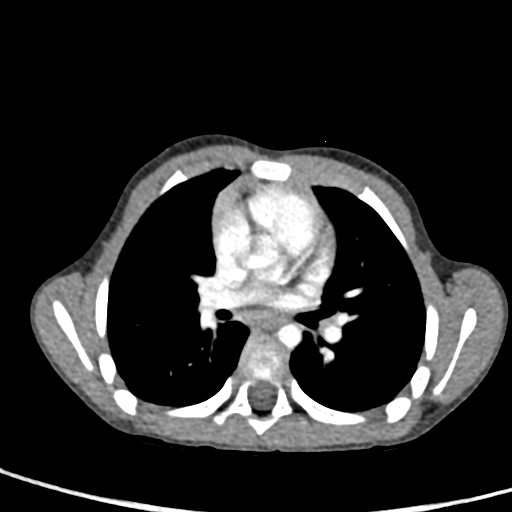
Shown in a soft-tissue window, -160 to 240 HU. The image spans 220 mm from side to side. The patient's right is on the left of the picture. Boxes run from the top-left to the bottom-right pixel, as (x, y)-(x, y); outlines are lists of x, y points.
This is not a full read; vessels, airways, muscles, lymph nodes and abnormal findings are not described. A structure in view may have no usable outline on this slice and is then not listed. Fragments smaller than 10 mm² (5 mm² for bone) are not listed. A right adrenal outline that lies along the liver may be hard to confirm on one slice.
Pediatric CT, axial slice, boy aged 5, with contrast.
Outlined structures:
[{"structure": "spinal canal", "location": ["(250, 383)-(276, 410)"]},
{"structure": "right lung", "location": ["outline (215, 170) (235, 175) (215, 194) (209, 210) (213, 271) (207, 274) (187, 273) (195, 285) (199, 331) (202, 334) (209, 331) (211, 336) (208, 364) (212, 365) (212, 353) (221, 324) (238, 322) (245, 327) (247, 334) (235, 366) (212, 395) (185, 405) (157, 403) (133, 393) (114, 360) (108, 336) (110, 283) (130, 235) (150, 207) (175, 186)"]},
{"structure": "left lung", "location": ["outline (317, 187) (344, 190) (378, 214) (403, 248) (423, 300) (425, 330) (412, 375) (389, 401) (367, 409) (343, 411) (316, 401) (302, 389) (290, 368) (290, 357) (306, 334) (315, 342) (322, 342) (319, 352) (326, 363) (331, 362) (344, 326) (357, 317) (337, 310) (320, 319) (314, 327) (297, 319) (299, 314) (312, 312) (321, 306) (324, 288) (336, 262) (336, 228) (315, 192) with a hole (357, 287) (362, 288) (358, 295) (351, 298) (343, 296) (346, 291)"]},
{"structure": "heart", "location": ["outline (271, 188) (314, 204) (333, 229) (333, 264) (316, 304) (310, 309) (287, 310) (266, 304) (235, 305) (222, 295) (217, 285) (214, 219) (242, 198)"]},
{"structure": "thymus", "location": ["outline (243, 175) (249, 175) (257, 180) (255, 188) (253, 190) (243, 191) (237, 199) (214, 213) (214, 205) (220, 192) (237, 178)", "(284, 178)-(316, 202)"]},
{"structure": "esophagus", "location": ["(254, 321)-(273, 334)"]},
{"structure": "skeleton", "location": ["outline (55, 301) (61, 304) (71, 319) (79, 343) (92, 365) (92, 368) (90, 370) (84, 365) (77, 350) (59, 324) (54, 313) (53, 304)", "(95, 279)-(107, 336)", "(99, 354)-(115, 383)", "(114, 390)-(136, 414)", "(162, 171)-(186, 191)", "outline (228, 379) (231, 379) (231, 390) (228, 397) (206, 416) (182, 417) (171, 415) (169, 413) (173, 410) (193, 406) (208, 400) (224, 386)", "outline (246, 382) (249, 382) (246, 389) (246, 397) (250, 407) (250, 413) (248, 415) (242, 415) (240, 413) (233, 412) (228, 414) (220, 424) (217, 423) (214, 419) (229, 409) (235, 401) (241, 386)", "outline (280, 389) (284, 392) (291, 411) (287, 414) (281, 415) (269, 427) (259, 434) (250, 424) (249, 420) (254, 419) (259, 421) (266, 421) (272, 419) (274, 417) (272, 411) (277, 402) (278, 392)", "(251, 365)-(270, 378)", "(252, 161)-(290, 180)", "outline (293, 380) (309, 398) (318, 404) (331, 410) (360, 416) (363, 418) (363, 420) (351, 424) (334, 424) (315, 419) (292, 396) (291, 383)", "outline (365, 188) (368, 188) (385, 206) (399, 228) (404, 238) (405, 245) (396, 236) (381, 215) (370, 204) (359, 197) (359, 195) (364, 191)", "(386, 397)-(410, 422)", "(411, 366)-(429, 397)", "(425, 306)-(438, 359)", "outline (470, 308) (475, 312) (475, 325) (464, 340) (445, 385) (439, 393) (435, 394) (434, 388) (444, 377) (453, 359) (460, 339) (460, 332) (464, 315) (466, 311)"]},
{"structure": "outer skin contour", "location": ["outline (210, 134) (232, 136) (271, 148) (336, 148) (374, 162) (406, 188) (440, 250) (452, 258) (486, 270) (501, 285) (510, 298) (510, 329) (480, 383) (437, 424) (398, 447) (343, 455) (248, 455) (179, 448) (115, 429) (88, 407) (58, 375) (40, 348) (32, 328) (31, 306) (36, 292) (92, 243) (139, 169) (182, 140)"]}]